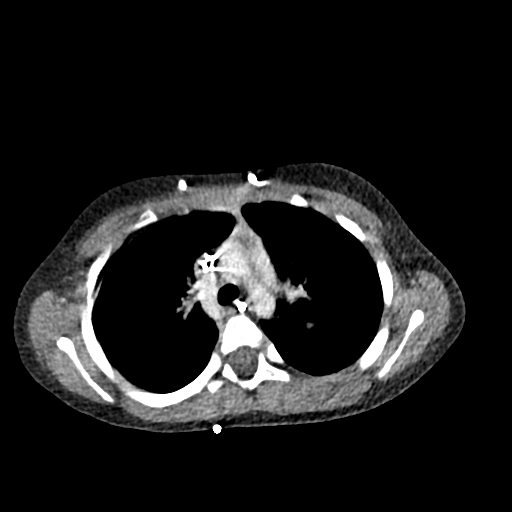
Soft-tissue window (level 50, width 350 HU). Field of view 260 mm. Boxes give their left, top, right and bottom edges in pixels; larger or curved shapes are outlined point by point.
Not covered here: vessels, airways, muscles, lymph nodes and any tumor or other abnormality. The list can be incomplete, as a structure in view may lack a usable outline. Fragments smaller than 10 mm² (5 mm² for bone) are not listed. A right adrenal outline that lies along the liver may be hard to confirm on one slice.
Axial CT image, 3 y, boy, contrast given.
Anatomy:
- Right lung: outline (196, 211) (226, 213) (233, 218) (227, 236) (194, 260) (192, 274) (187, 281) (185, 304) (189, 308) (196, 303) (200, 305) (215, 324) (217, 339) (206, 365) (195, 378) (173, 391) (150, 391) (128, 380) (108, 359) (94, 330) (94, 305) (106, 264) (127, 240) (160, 220); 42.8 cm²
- Spinal canal: outline (244, 346) (251, 348) (257, 354) (257, 367) (253, 374) (248, 377) (237, 374) (232, 369) (230, 364) (230, 358) (233, 352) (238, 348)
- Thymus: outline (237, 209) (239, 210) (243, 220) (252, 229) (254, 233) (248, 241) (245, 241) (241, 237) (232, 237) (230, 235) (237, 221) (237, 219) (231, 212); 1.1 cm²
- Esophagus: left=230, top=296, right=251, bottom=314
- Left lung: outline (264, 202) (278, 202) (317, 212) (357, 240) (375, 266) (382, 303) (377, 328) (359, 356) (344, 367) (320, 375) (303, 371) (286, 361) (264, 331) (263, 322) (280, 317) (281, 301) (291, 306) (297, 302) (309, 303) (313, 299) (307, 288) (308, 277) (295, 282) (288, 274) (281, 275) (264, 239) (250, 224) (250, 206) with a hole (307, 319) (318, 324) (307, 330) (304, 325); 37.8 cm²
- Bones: outline (61, 337) (65, 337) (72, 342) (76, 356) (81, 366) (91, 380) (111, 398) (110, 401) (105, 399) (89, 384) (69, 355) (59, 348) (57, 341); outline (108, 250) (108, 255) (95, 278) (95, 282) (91, 291) (90, 297) (92, 300) (92, 304) (89, 319) (95, 339) (112, 370) (112, 378) (108, 376) (93, 360) (87, 349) (82, 335) (82, 316) (83, 312) (88, 305) (88, 288) (86, 284) (89, 277) (88, 274) (92, 265); outline (214, 354) (217, 355) (219, 358) (220, 364) (218, 368) (210, 376) (207, 382) (199, 391) (176, 403) (161, 407) (150, 406) (133, 398) (128, 393) (129, 391) (147, 392) (152, 394) (168, 394) (175, 392) (197, 378) (209, 364); left=136, top=211, right=155, bottom=227; left=208, top=381, right=221, bottom=392; outline (240, 315) (243, 315) (248, 318) (255, 325) (261, 333) (261, 338) (256, 346) (252, 347) (250, 345) (243, 344) (239, 345) (235, 349) (227, 353) (224, 353) (221, 350) (221, 347) (222, 335) (226, 328) (226, 325) (231, 318); left=222, top=364, right=237, bottom=381; outline (260, 354) (263, 355) (265, 361) (268, 364) (278, 370) (285, 372) (288, 376) (288, 379) (286, 381) (279, 379) (263, 379) (252, 388) (243, 387) (240, 384) (240, 382) (250, 380) (257, 371) (258, 357); left=267, top=344, right=281, bottom=361; left=291, top=195, right=306, bottom=205; left=336, top=215, right=365, bottom=240; outline (383, 328) (387, 329) (387, 338) (384, 346) (376, 359) (371, 364) (363, 368) (360, 364) (361, 358) (377, 334); outline (379, 261) (385, 262) (392, 278) (392, 297) (389, 304) (387, 304) (384, 299) (382, 283) (377, 265); outline (416, 310) (420, 310) (423, 313) (423, 320) (408, 335) (401, 351) (389, 369) (383, 375) (380, 376) (379, 373) (385, 363) (397, 350) (404, 339) (410, 322) (410, 318)
- Skin surface: outline (288, 162) (332, 164) (371, 183) (441, 261) (459, 287) (464, 303) (462, 327) (441, 358) (409, 388) (373, 409) (327, 421) (212, 431) (153, 432) (113, 425) (86, 415) (61, 401) (30, 375) (20, 359) (14, 339) (13, 321) (18, 297) (34, 269) (79, 213) (97, 196) (120, 183) (146, 176) (217, 172)